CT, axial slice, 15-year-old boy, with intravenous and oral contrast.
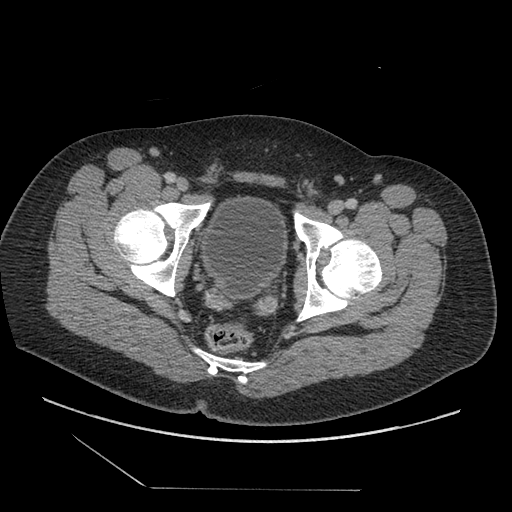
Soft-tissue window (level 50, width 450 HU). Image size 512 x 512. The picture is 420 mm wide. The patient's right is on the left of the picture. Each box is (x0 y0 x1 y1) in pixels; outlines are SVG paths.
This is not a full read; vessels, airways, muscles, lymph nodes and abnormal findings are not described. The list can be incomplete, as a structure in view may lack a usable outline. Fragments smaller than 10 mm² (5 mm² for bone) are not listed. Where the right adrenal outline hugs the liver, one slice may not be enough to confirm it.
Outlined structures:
Urinary bladder: outline M239 196L261 198L280 212L286 228L287 249L281 268L263 290L250 297L236 299L226 295L209 275L202 258L201 240L218 205Z
Rectum: (203 319 253 354)
Right femoral head: (114 210 166 263)
Left femoral head: outline M348 239L365 242L376 255L381 269V279L378 284L370 291L352 299H347L334 293L322 278V270L329 264L332 257L331 247Z
Other bones: outline M170 202L186 205L209 203L203 219L190 230L187 242L177 261L176 274L174 276L175 293L172 296L166 295L147 284L131 270L133 264L146 266L149 262L165 261L173 251L175 229L159 212L154 210L157 206Z; outline M196 349H199L203 352L219 358L229 360H240L249 363L263 362L265 365L245 373L241 370L230 371L217 365V371L214 374H211L208 371L210 364L195 351Z; (238 376 247 382); outline M296 212L308 219L326 223L341 233L342 236L338 240L326 248L322 246L319 249L315 260V280L322 289L328 288L347 302L345 307L341 309L314 315L299 321L298 318L303 309L308 288L306 268L308 252L305 242L298 237L295 229L294 215Z
Outer skin contour: outline M237 114L279 116L306 122L368 154L399 156L425 164L445 175L464 192L481 225L495 285V329L480 359L414 395L378 409L309 425L250 427L223 423L198 413L163 411L130 401L18 345L1 290V231L22 194L44 165L67 146L93 134L126 128H157Z